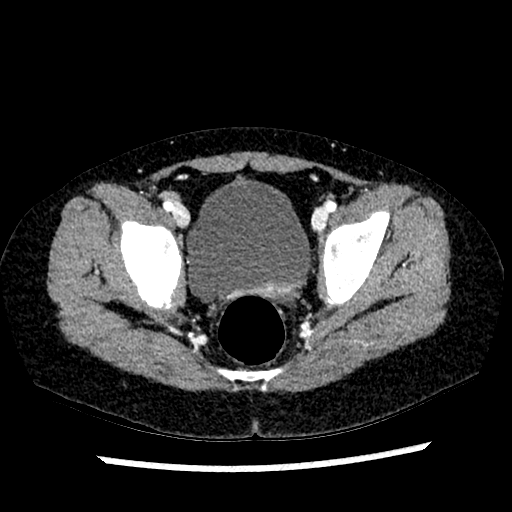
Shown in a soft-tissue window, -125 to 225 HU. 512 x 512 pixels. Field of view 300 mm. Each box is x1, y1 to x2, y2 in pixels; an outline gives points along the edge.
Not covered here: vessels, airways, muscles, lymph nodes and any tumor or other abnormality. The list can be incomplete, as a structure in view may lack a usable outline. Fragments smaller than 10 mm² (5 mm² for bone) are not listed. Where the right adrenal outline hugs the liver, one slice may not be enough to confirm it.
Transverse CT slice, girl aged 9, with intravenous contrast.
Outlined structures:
Urinary bladder: outline [242, 179, 267, 184, 290, 201, 309, 246, 310, 265, 306, 274, 297, 281, 236, 289, 207, 303, 196, 297, 189, 286, 188, 232, 214, 190]. Rectum at outline [243, 294, 255, 294, 274, 303, 285, 322, 286, 338, 281, 352, 274, 360, 263, 365, 247, 366, 234, 361, 223, 352, 216, 339, 218, 322, 225, 307, 233, 298]. Uterus and cervix: x1=255 y1=285 x2=291 y2=293. The bones are at outline [126, 221, 135, 221, 147, 226, 161, 226, 171, 234, 176, 243, 181, 260, 180, 272, 170, 296, 170, 306, 167, 308, 165, 303, 161, 307, 154, 307, 143, 300, 126, 270, 120, 248, 122, 225]; x1=219 y1=369 x2=280 y2=380; outline [379, 211, 387, 212, 389, 218, 366, 278, 347, 300, 342, 303, 330, 303, 323, 269, 323, 256, 328, 236, 343, 225, 365, 221, 373, 213]. Skin surface at outline [228, 126, 298, 130, 373, 152, 425, 175, 456, 198, 480, 222, 499, 256, 502, 279, 491, 337, 478, 370, 468, 381, 397, 415, 342, 433, 283, 441, 201, 441, 163, 435, 101, 413, 59, 397, 33, 379, 16, 343, 1, 298, 1, 250, 23, 216, 79, 174, 124, 152, 170, 136].